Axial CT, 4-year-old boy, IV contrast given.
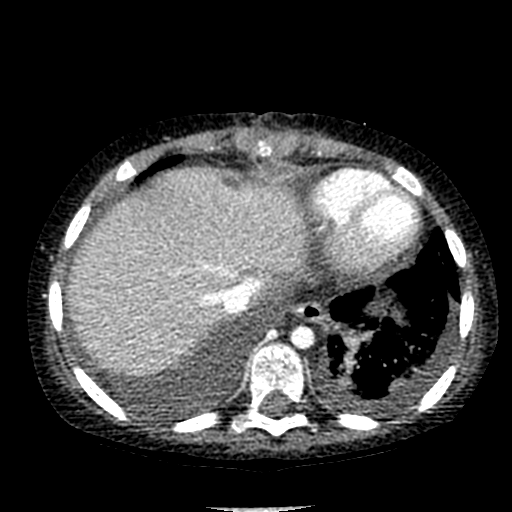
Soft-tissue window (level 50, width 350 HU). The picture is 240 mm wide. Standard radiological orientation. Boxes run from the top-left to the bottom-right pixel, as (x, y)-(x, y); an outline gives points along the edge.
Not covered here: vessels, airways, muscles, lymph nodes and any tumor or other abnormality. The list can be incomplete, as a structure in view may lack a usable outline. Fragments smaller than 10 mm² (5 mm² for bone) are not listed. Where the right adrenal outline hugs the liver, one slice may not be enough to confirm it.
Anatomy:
- Spinal canal: (263, 393)-(290, 416)
- Right lung: (143, 156)-(181, 175)
- Left lung: outline (434, 227) (443, 232) (459, 269) (460, 298) (451, 310) (437, 347) (426, 362) (393, 382) (385, 396) (364, 399) (355, 393) (351, 374) (355, 355) (366, 335) (333, 319) (330, 303) (338, 295) (358, 288) (383, 288) (390, 276) (412, 260) (424, 234)
- Heart: outline (337, 163) (376, 168) (413, 196) (421, 212) (423, 229) (419, 242) (404, 259) (363, 275) (338, 273) (322, 260) (304, 214) (303, 192) (315, 171)
- Esophagus: (295, 301)-(323, 323)
- Liver: outline (182, 173) (208, 173) (231, 187) (259, 184) (288, 190) (296, 199) (303, 218) (305, 265) (294, 275) (268, 275) (255, 295) (171, 367) (145, 377) (120, 375) (98, 364) (76, 335) (68, 308) (72, 263) (86, 234) (111, 209) (146, 184)
- Bones: (49, 283)-(62, 329); outline (85, 206) (89, 208) (87, 218) (76, 238) (69, 246) (66, 246) (65, 239) (68, 228) (76, 214); outline (76, 368) (82, 370) (117, 405) (122, 412) (124, 419) (120, 419) (107, 411) (88, 394) (77, 379) (74, 371); (117, 162)-(135, 179); (175, 414)-(214, 431); outline (251, 411) (254, 411) (258, 414) (274, 420) (280, 420) (285, 417) (290, 418) (296, 415) (301, 415) (305, 418) (306, 422) (302, 425) (289, 427) (278, 435) (274, 435) (266, 429) (256, 426) (250, 426) (242, 432) (236, 432) (232, 427) (233, 420) (240, 414) (248, 414); (251, 345)-(303, 406); (258, 142)-(271, 155); (340, 414)-(375, 429); (393, 168)-(421, 194); outline (451, 367) (454, 369) (453, 377) (444, 392) (439, 399) (430, 407) (421, 410) (420, 407) (426, 393); (446, 230)-(465, 265); (460, 294)-(473, 336)
- Skin surface: outline (215, 112) (316, 113) (357, 122) (413, 146) (451, 180) (471, 210) (487, 245) (497, 291) (498, 328) (482, 373) (450, 419) (408, 439) (354, 453) (303, 460) (218, 461) (149, 451) (103, 439) (72, 426) (53, 408) (32, 361) (26, 309) (30, 263) (50, 211) (80, 168) (119, 137) (159, 120)